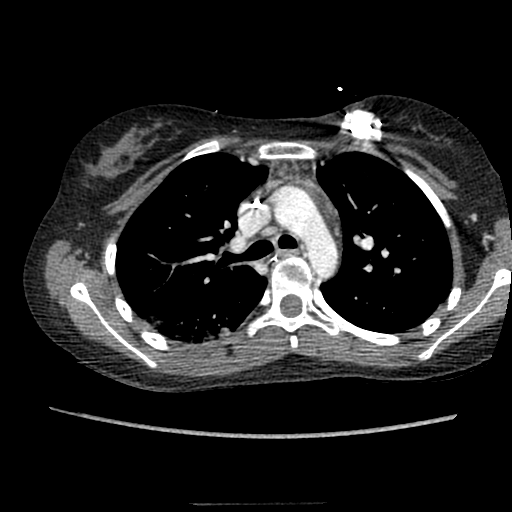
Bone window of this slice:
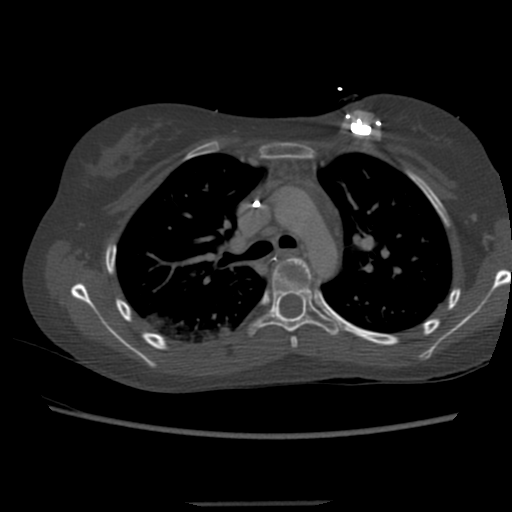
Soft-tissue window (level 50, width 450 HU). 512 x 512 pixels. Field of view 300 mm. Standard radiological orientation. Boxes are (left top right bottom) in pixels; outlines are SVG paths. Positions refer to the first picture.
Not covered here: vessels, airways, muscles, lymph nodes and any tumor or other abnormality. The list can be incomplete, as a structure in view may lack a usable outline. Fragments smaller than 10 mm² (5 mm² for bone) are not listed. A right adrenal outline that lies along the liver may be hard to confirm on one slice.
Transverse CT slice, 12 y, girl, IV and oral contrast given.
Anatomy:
- Right breast: outline M164 104L186 105L212 112L224 118L225 125L218 133L156 162L105 205L83 207L62 197V181L70 156L92 129L122 112Z
- Right lung: outline M217 153L227 154L255 168L261 166L266 170L265 176L237 204L233 232L215 251L179 261H165L149 251L145 253L158 266L169 267L166 278L152 291L163 286L179 266L210 262L216 268L225 252L243 254L261 240L271 245L268 253L256 259L232 261L225 267L233 271L236 266H248L264 279L265 287L259 300L235 327L230 325L226 316L215 329H199L196 324L191 331L181 332L178 328L184 324L183 320L173 323L156 313L143 317L129 303L116 271L118 242L134 213L175 169L197 156Z with a hole M225 218L230 220L232 228L222 235L217 229Z with a hole M203 235H213L214 238L198 244L195 239Z
- Esophagus: (265 252 282 265)
- Spinal canal: (280 295 301 316)
- Left lung: outline M351 152L378 158L403 173L428 200L447 237L451 254V282L447 294L421 322L400 331H375L349 321L325 299L321 289L342 268L344 230L340 212L320 184L317 172L336 157Z with a hole M341 182L358 205L356 210L348 202Z with a hole M358 227L374 237L376 245L370 252L359 250L351 243Z with a hole M384 246L390 251L385 259L379 254Z with a hole M370 259L374 269L369 273L361 270L360 267Z with a hole M395 265L400 267L402 272L392 277V269Z
- Left breast: outline M374 96L412 100L435 108L462 124L497 174L502 199L489 201L472 195L429 159L393 141H343L324 136L322 122L326 116L348 104Z
- Bones: outline M78 282H81L86 287L91 301L107 324L132 347L153 361L155 363L154 366L149 365L135 352L119 341L101 322L98 315L89 305L72 296L70 289L74 284Z; (105 244 116 273); (115 298 131 321); (142 331 166 349); (185 141 218 159); outline M292 256L301 258L306 263L310 279L308 280L303 268L299 265L282 263L279 271L289 280L302 284L308 283L312 291L316 288L324 301L347 322L363 330L393 335L397 338V342L391 345L376 344L343 329H340L335 335H331L320 326L309 323L292 331L274 324L265 325L257 328L250 335L249 326L266 314L272 305L274 268Z with a hole M289 293L301 298L302 311L295 317L287 318L281 314L279 303L282 297Z; (259 142 313 158); (262 290 269 304); (290 336 297 347); outline M407 171L421 178L437 196L445 210V213L449 221L448 226L446 225L423 190L408 175L406 172Z; outline M500 269H506L509 271V282L507 284L497 287L490 294L487 300L476 313L437 344L429 357L420 358L419 356L423 352L433 345L440 337L449 331L479 305L492 287L495 273Z; (422 318 439 335); (447 288 460 309)
- Skin surface: outline M381 94L419 100L456 118L477 139L499 180L510 211V302L503 314L495 344L480 365L415 383L334 377L304 383L169 393L127 385L83 365L40 328L24 292L26 257L32 239L56 196L73 149L97 124L126 110L152 104H183L256 119L303 118L326 114L357 100Z